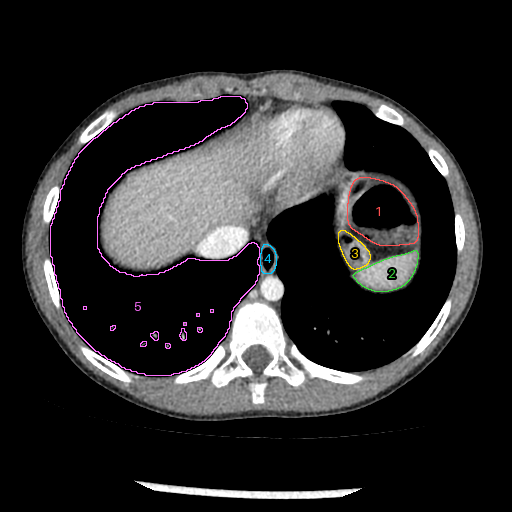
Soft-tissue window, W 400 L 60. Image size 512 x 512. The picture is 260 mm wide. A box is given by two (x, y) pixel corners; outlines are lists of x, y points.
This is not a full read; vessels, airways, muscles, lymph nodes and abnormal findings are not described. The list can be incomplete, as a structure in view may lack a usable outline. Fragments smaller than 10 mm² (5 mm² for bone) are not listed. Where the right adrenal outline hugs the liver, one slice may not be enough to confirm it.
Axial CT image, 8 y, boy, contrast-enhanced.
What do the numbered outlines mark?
1: large intestine
2: spleen
3: stomach
4: esophagus
5: right lung
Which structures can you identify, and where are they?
| Label | Position |
|---|---|
| Right lung | outline (220, 96) (244, 98) (247, 103) (245, 112) (202, 141) (136, 165) (123, 173) (107, 190) (99, 208) (97, 247) (111, 266) (120, 272) (138, 276) (163, 272) (187, 258) (227, 260) (254, 242) (259, 247) (259, 274) (255, 284) (233, 308) (225, 336) (204, 361) (171, 375) (137, 373) (95, 351) (76, 332) (64, 312) (50, 256) (50, 225) (60, 199) (60, 189) (78, 153) (131, 110) (153, 102) (197, 102) |
| Liver | outline (244, 122) (249, 126) (242, 143) (242, 183) (245, 203) (251, 214) (250, 225) (218, 226) (182, 255) (151, 269) (135, 269) (111, 259) (102, 246) (101, 223) (108, 199) (117, 185) (136, 170) (187, 152) |
| Spinal canal | outline (253, 344) (261, 344) (271, 351) (271, 360) (263, 368) (251, 368) (244, 362) (242, 358) (243, 351) |
| Heart | outline (292, 103) (322, 106) (337, 116) (344, 131) (339, 168) (324, 187) (307, 199) (266, 213) (254, 213) (248, 206) (244, 185) (243, 152) (247, 132) (265, 113) |
| Esophagus | outline (263, 244) (270, 245) (274, 249) (276, 254) (276, 265) (271, 273) (263, 273) (261, 271) (260, 253) |
| Left lung | outline (335, 102) (358, 104) (380, 120) (402, 128) (445, 181) (453, 209) (455, 270) (445, 300) (431, 324) (394, 359) (355, 371) (327, 367) (309, 359) (289, 335) (282, 320) (286, 286) (276, 270) (280, 255) (268, 237) (268, 230) (282, 214) (318, 200) (328, 200) (329, 237) (347, 279) (360, 292) (385, 298) (405, 292) (414, 285) (424, 259) (424, 223) (416, 194) (401, 177) (365, 165) (356, 169) (346, 165) (346, 126) (333, 105) |
| Stomach | outline (340, 230) (345, 230) (350, 233) (360, 241) (369, 251) (370, 259) (366, 265) (356, 269) (353, 269) (348, 265) (338, 243) (338, 232) |
| Large intestine | outline (359, 177) (383, 180) (396, 186) (405, 195) (417, 215) (418, 237) (414, 243) (379, 245) (350, 227) (347, 220) (348, 195) (353, 181) |
| Spleen | outline (413, 250) (416, 250) (418, 253) (417, 264) (410, 279) (401, 287) (388, 291) (374, 291) (362, 286) (352, 275) (355, 272) (383, 259) |
| Bones | (43, 187)-(58, 221); (44, 260)-(58, 306); outline (110, 112) (114, 115) (108, 124) (90, 139) (85, 142) (82, 142) (80, 140) (80, 137) (88, 126) (105, 113); outline (82, 348) (86, 348) (114, 364) (122, 370) (130, 380) (125, 382) (102, 371) (84, 355); outline (220, 346) (224, 349) (224, 355) (205, 378) (186, 383) (176, 382) (175, 380) (178, 376) (204, 363); outline (256, 302) (265, 304) (275, 313) (285, 342) (284, 355) (296, 369) (303, 373) (304, 379) (300, 384) (294, 386) (281, 376) (265, 374) (264, 370) (273, 359) (273, 355) (263, 344) (255, 343) (248, 346) (241, 354) (251, 374) (236, 376) (225, 385) (218, 387) (212, 382) (212, 377) (231, 355) (230, 342) (236, 315) (246, 304); (252, 384)-(265, 403); outline (292, 346) (295, 346) (301, 355) (315, 364) (332, 370) (353, 374) (359, 376) (361, 379) (354, 383) (344, 384) (332, 382) (317, 376) (313, 377) (305, 368) (304, 365) (292, 354); (376, 105)-(403, 124); outline (448, 301) (450, 303) (449, 313) (440, 330) (422, 351) (414, 355) (413, 354) (417, 345) (432, 325) (443, 306); (429, 149)-(448, 175); (455, 215)-(465, 250) |
| Skin surface | outline (267, 70) (307, 72) (381, 94) (407, 110) (447, 148) (469, 186) (479, 217) (482, 256) (475, 294) (453, 336) (424, 369) (387, 396) (359, 409) (317, 417) (226, 421) (190, 421) (162, 415) (116, 395) (90, 378) (70, 359) (43, 321) (30, 296) (23, 269) (22, 231) (26, 209) (34, 187) (53, 155) (73, 131) (110, 98) (138, 85) (182, 74) |